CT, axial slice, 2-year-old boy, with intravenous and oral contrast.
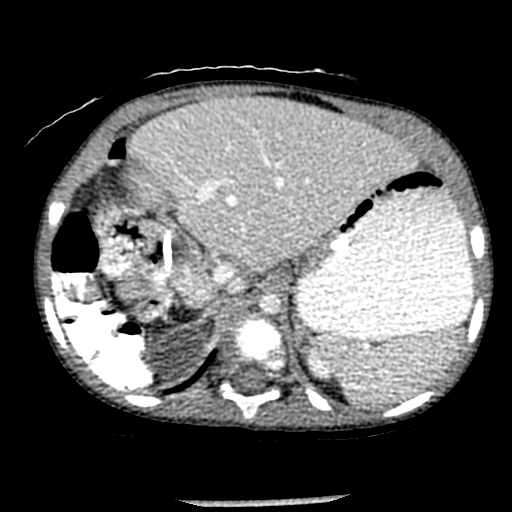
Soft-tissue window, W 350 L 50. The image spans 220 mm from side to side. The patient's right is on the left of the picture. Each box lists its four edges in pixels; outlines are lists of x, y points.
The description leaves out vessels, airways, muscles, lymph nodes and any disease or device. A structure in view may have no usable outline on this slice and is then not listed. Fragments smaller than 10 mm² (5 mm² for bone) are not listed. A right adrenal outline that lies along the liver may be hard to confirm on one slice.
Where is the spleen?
Outline (453, 328) (463, 328) (465, 337) (447, 371) (420, 393) (381, 410) (361, 409) (347, 400) (316, 344) (318, 337) (332, 337) (383, 345); area 14.2 cm².
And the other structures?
Vertebral canal: left=232, top=361, right=269, bottom=394
Liver: outline (227, 95) (286, 98) (347, 116) (399, 138) (416, 152) (419, 163) (377, 184) (300, 252) (262, 272) (255, 271) (233, 255) (196, 238) (180, 221) (177, 211) (132, 199) (119, 176) (128, 160) (128, 146) (140, 127) (184, 104); area 61.3 cm²
Stomach: outline (418, 168) (431, 170) (444, 178) (463, 215) (475, 281) (475, 298) (469, 315) (459, 325) (384, 343) (327, 334) (308, 337) (293, 318) (296, 281) (322, 255) (330, 230) (364, 196) (382, 183); area 42.8 cm²
Duodenum: outline (167, 229) (172, 231) (173, 261) (178, 270) (187, 276) (194, 286) (193, 290) (184, 296) (182, 296) (171, 285) (164, 271) (162, 262) (162, 246) (163, 234) (164, 231); area 1.8 cm²
Small bowel: left=111, top=274, right=147, bottom=310; area 1.8 cm²
Large bowel: outline (101, 197) (125, 198) (171, 218) (171, 223) (161, 231) (160, 264) (165, 282) (174, 291) (174, 296) (162, 319) (146, 324) (134, 314) (149, 291) (143, 274) (131, 273) (100, 283) (107, 298) (146, 330) (144, 360) (154, 381) (149, 387) (135, 392) (116, 391) (91, 370) (66, 337) (53, 300) (49, 249) (54, 232) (70, 208); left=105, top=131, right=130, bottom=164; area 31.7 cm²
Left adrenal: left=293, top=323, right=314, bottom=352
Right kidney: left=146, top=326, right=208, bottom=377; area 4.4 cm²
Left kidney: left=306, top=345, right=332, bottom=380; area 1.1 cm²
Bone: left=45, top=299, right=66, bottom=347; left=49, top=202, right=64, bottom=224; left=126, top=395, right=159, bottom=406; outline (223, 384) (228, 384) (235, 394) (244, 397) (262, 395) (272, 390) (276, 390) (279, 393) (279, 395) (274, 399) (269, 399) (260, 403) (256, 407) (255, 412) (252, 416) (246, 417) (244, 415) (244, 411) (233, 399) (224, 397) (223, 393) (225, 391) (221, 388); left=237, top=320, right=279, bottom=359; left=267, top=360, right=282, bottom=368; left=306, top=389, right=330, bottom=410; left=385, top=392, right=432, bottom=415; left=468, top=299, right=483, bottom=341; left=471, top=226, right=484, bottom=257
Body surface (skin): outline (219, 77) (294, 82) (396, 104) (430, 120) (460, 151) (475, 181) (489, 227) (493, 256) (491, 306) (481, 341) (469, 366) (448, 393) (426, 411) (398, 423) (347, 432) (278, 433) (171, 424) (132, 415) (101, 401) (68, 373) (54, 353) (42, 325) (33, 280) (40, 217) (54, 181) (93, 128) (120, 104) (171, 84)